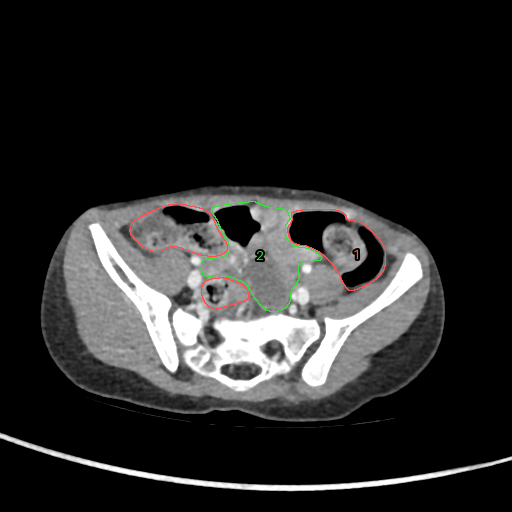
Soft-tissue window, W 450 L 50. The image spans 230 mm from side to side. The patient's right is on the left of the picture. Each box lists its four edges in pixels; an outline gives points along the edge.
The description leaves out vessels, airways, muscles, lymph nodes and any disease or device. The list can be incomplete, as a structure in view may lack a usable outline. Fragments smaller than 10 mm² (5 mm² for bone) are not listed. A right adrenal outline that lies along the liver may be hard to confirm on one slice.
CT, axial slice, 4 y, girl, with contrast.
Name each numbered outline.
1: large intestine
2: small intestine
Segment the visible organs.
Small intestine: outline (248, 201) (287, 210) (290, 219) (285, 225) (285, 234) (289, 242) (309, 248) (321, 256) (320, 260) (304, 261) (298, 266) (299, 278) (291, 289) (290, 301) (278, 311) (265, 310) (242, 281) (225, 275) (204, 276) (200, 268) (203, 259) (220, 257) (229, 251) (228, 242) (211, 208)
Large intestine: outline (176, 203) (203, 208) (209, 212) (227, 244) (227, 250) (216, 256) (201, 255) (176, 246) (161, 251) (152, 251) (140, 245) (130, 234) (130, 225) (135, 219) (161, 206); left=201, top=277, right=249, bottom=309; outline (302, 209) (335, 209) (343, 212) (349, 220) (366, 225) (379, 238) (385, 249) (385, 266) (381, 274) (362, 287) (348, 290) (332, 264) (322, 254) (290, 240) (287, 227) (292, 219) (291, 212)
Bones: outline (94, 223) (99, 224) (127, 266) (147, 286) (163, 294) (170, 301) (167, 318) (178, 359) (177, 367) (173, 371) (167, 368) (159, 356) (139, 310) (103, 266) (89, 228); left=173, top=309, right=202, bottom=345; outline (278, 314) (301, 320) (315, 320) (319, 327) (318, 337) (287, 371) (275, 373) (247, 389) (236, 390) (214, 377) (198, 372) (186, 362) (186, 351) (199, 346) (206, 350) (215, 350) (225, 341) (215, 327) (216, 322) (246, 322) with a hole (274, 338) (284, 345) (286, 353) (279, 363) (267, 359) (259, 349) (263, 343) with a hole (242, 360) (257, 363) (262, 367) (262, 372) (250, 380) (232, 380) (219, 372) (222, 364); outline (408, 253) (413, 254) (420, 263) (421, 277) (391, 303) (358, 324) (348, 334) (333, 359) (322, 384) (316, 386) (308, 384) (302, 377) (302, 370) (325, 336) (324, 319) (326, 317) (331, 319) (347, 318) (371, 304) (390, 284)
Skin surface: outline (213, 185) (275, 185) (320, 192) (370, 210) (416, 235) (435, 262) (444, 298) (441, 338) (426, 367) (397, 391) (345, 417) (319, 422) (271, 421) (236, 412) (171, 413) (103, 397) (70, 381) (46, 347) (40, 317) (48, 266) (66, 230) (81, 214) (101, 204) (176, 194)